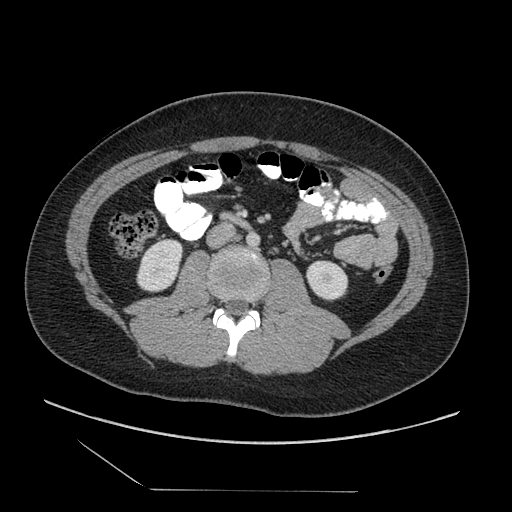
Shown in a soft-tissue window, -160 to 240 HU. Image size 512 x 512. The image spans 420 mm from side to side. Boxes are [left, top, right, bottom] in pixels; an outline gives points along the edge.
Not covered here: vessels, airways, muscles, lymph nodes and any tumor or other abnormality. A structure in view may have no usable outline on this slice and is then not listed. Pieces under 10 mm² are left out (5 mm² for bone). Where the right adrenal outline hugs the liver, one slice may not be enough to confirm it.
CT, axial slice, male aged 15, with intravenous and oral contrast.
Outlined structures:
| Organ or tissue | Where |
|---|---|
| Large bowel | [106, 207, 159, 260]; [372, 266, 392, 283]; area 15.3 cm² |
| Right kidney | [137, 239, 182, 291]; area 12.0 cm² |
| Small bowel | outline 223,151 238,153 243,161 243,171 232,183 223,184 217,190 183,195 186,201 195,201 213,213 206,231 200,238 194,241 183,239 167,224 164,215 154,203 156,180 159,175 174,172 188,163 216,160; outline 267,148 294,154 325,168 337,188 343,178 352,177 378,192 398,221 395,260 362,269 333,257 334,245 342,238 355,234 378,236 372,225 355,220 335,221 306,230 300,236 300,243 307,259 297,255 282,227 294,211 299,197 298,187 295,181 286,182 280,177 268,179 258,169 254,158; area 84.5 cm² |
| Duodenum | outline 226,211 229,211 237,217 245,220 253,229 243,229 233,222 222,218 220,216 220,213; area 1.9 cm² |
| Left kidney | [306, 261, 347, 300]; area 8.9 cm² |
| Bone | outline 218,309 222,309 225,316 230,318 235,325 237,325 252,310 257,312 259,316 259,325 253,329 248,330 240,338 236,346 236,352 233,355 230,355 227,352 230,344 228,332 223,328 217,327 213,322 214,314 |
| Body surface (skin) | outline 233,91 302,96 362,114 405,141 437,178 453,208 465,244 469,298 465,323 455,348 442,366 420,384 379,405 349,415 290,419 221,403 170,401 127,393 66,364 37,335 24,293 26,259 40,213 67,171 89,148 128,122 185,98 |